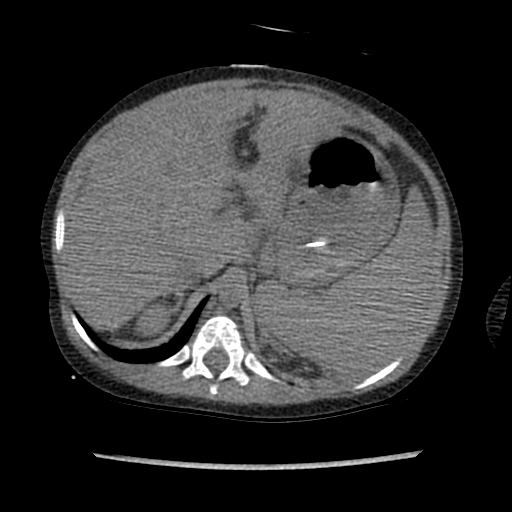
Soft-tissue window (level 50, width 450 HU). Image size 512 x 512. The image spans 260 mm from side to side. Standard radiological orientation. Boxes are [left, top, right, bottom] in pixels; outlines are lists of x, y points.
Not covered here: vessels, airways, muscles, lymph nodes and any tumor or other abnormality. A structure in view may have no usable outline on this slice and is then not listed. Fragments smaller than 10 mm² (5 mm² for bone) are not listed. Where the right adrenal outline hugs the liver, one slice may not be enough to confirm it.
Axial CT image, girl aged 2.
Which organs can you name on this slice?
Liver, right lung, right kidney, right adrenal gland, spinal canal, left adrenal gland, spleen and stomach.
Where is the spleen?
Outline 416,184 425,200 435,245 433,278 425,315 409,343 392,361 365,379 349,385 332,386 316,361 280,341 269,330 255,295 256,289 263,281 270,280 294,289 319,290 347,277 369,262 394,238 410,189; 43.4 cm².
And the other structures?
Liver: outline 232,88 310,92 358,114 384,138 360,127 346,125 311,142 293,163 285,181 283,197 286,205 281,219 264,236 252,257 243,262 227,263 201,279 151,299 108,331 97,330 75,306 66,275 69,217 96,148 108,132 151,104 195,92; 107.5 cm²
Right lung: outline 202,302 202,307 197,316 197,320 187,340 172,355 164,359 149,361 146,363 121,361 109,355 96,340 97,339 100,342 120,350 147,350 150,348 157,348 169,342 179,332; 3.6 cm²
Right kidney: outline 158,301 168,302 175,307 170,321 163,330 155,335 148,337 138,335 134,330 135,321 138,314 147,306; 2.7 cm²
Right adrenal gland: outline 194,283 195,284 186,293 177,313 177,301 174,297 158,298
Spinal canal: outline 212,349 220,349 224,351 228,356 228,362 226,367 218,374 211,372 204,361 205,354
Left adrenal gland: outline 252,294 255,298 262,321 266,329 277,341 294,353 297,358 296,363 289,363 281,360 275,353 268,348 266,348 263,352 260,351 257,321 251,297; 2.2 cm²
Stomach: outline 337,130 360,137 387,160 399,188 399,219 388,240 345,274 316,286 289,285 277,276 276,235 288,210 288,198 304,153; 36.5 cm²
Bones: [56, 214, 63, 248]; outline 73,317 81,326 90,342 94,346 93,347 85,341 78,333 73,323; [161, 346, 189, 365]; outline 219,316 231,320 235,325 234,329 239,335 243,356 239,362 239,367 235,363 233,369 238,372 241,371 248,378 245,384 242,384 232,375 220,378 222,372 230,363 230,356 221,340 218,338 215,342 217,345 214,344 208,349 201,359 202,363 211,374 211,377 206,377 201,373 196,373 188,377 183,374 194,361 192,355 193,345 202,327 210,319; [211, 388, 215, 393]; [245, 353, 271, 378]; outline 394,362 397,362 397,364 391,371 383,377 362,387 357,387 367,379
Skin surface: outline 227,64 261,64 297,70 361,90 406,117 425,138 443,171 455,202 462,236 463,268 457,307 441,345 428,364 405,388 383,401 291,421 260,421 150,405 115,396 93,386 72,368 56,342 50,322 40,235 46,199 62,162 84,133 109,108 134,90 177,72; [490, 299, 503, 325]